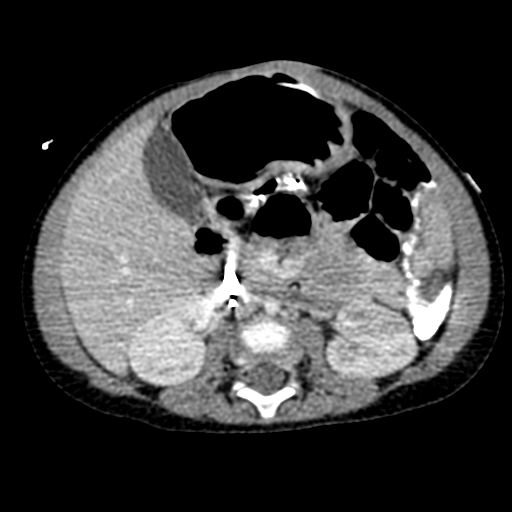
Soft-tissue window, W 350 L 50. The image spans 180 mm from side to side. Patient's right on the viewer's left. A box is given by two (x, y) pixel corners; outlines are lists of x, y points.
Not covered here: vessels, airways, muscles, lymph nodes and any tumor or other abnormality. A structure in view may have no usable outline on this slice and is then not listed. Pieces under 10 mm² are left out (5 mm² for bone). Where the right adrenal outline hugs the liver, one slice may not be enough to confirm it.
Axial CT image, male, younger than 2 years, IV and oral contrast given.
On this slice:
| Organ or tissue | Where |
|---|---|
| Liver | outline (155, 116) (157, 119) (141, 145) (139, 175) (153, 202) (188, 225) (190, 254) (203, 271) (208, 288) (202, 293) (191, 293) (171, 301) (144, 319) (127, 341) (127, 372) (120, 376) (105, 368) (88, 351) (75, 329) (61, 279) (62, 238) (72, 201) (89, 169) (124, 134) |
| Gallbladder | outline (155, 130) (162, 130) (168, 134) (190, 169) (191, 183) (199, 204) (196, 215) (190, 219) (180, 217) (165, 209) (154, 198) (144, 179) (141, 168) (142, 152) (148, 136) |
| Spleen | outline (430, 193) (440, 196) (447, 208) (453, 241) (453, 264) (443, 274) (440, 288) (433, 293) (428, 289) (428, 280) (416, 277) (411, 268) (413, 254) (423, 242) (422, 202) (425, 196) |
| Stomach | outline (265, 71) (297, 76) (342, 108) (347, 123) (347, 141) (342, 154) (316, 174) (283, 167) (253, 185) (239, 188) (205, 181) (194, 171) (174, 139) (168, 115) (179, 103) (224, 80) |
| Pancreas | (239, 239)-(277, 291) |
| Duodenum | outline (212, 193) (238, 194) (245, 198) (248, 205) (243, 224) (236, 231) (235, 265) (242, 288) (238, 294) (228, 298) (216, 295) (207, 271) (195, 258) (192, 248) (192, 227) (201, 212) (201, 198); (278, 278)-(309, 308) |
| Small intestine | outline (380, 150) (404, 157) (417, 175) (409, 197) (411, 230) (401, 241) (395, 262) (406, 282) (405, 305) (397, 309) (371, 299) (352, 297) (341, 304) (331, 318) (315, 317) (308, 309) (312, 296) (310, 284) (292, 273) (292, 261) (277, 253) (275, 241) (253, 235) (248, 224) (262, 204) (278, 192) (299, 194) (315, 207) (314, 194) (318, 182) (341, 157) (351, 152) (361, 160) (371, 161) |
| Large intestine | outline (281, 172) (294, 172) (298, 174) (307, 184) (308, 190) (305, 193) (299, 193) (288, 189) (281, 189) (269, 195) (252, 212) (250, 212) (251, 203) (245, 195) (245, 192) (262, 183) (275, 174); outline (355, 108) (373, 113) (395, 130) (422, 158) (434, 179) (433, 186) (419, 199) (418, 227) (409, 254) (409, 271) (419, 282) (414, 292) (427, 300) (434, 301) (449, 279) (452, 280) (452, 288) (438, 328) (426, 339) (417, 337) (413, 331) (407, 303) (409, 282) (401, 265) (403, 243) (413, 230) (414, 212) (411, 199) (418, 186) (418, 172) (411, 161) (399, 152) (378, 149) (370, 159) (365, 159) (354, 150) (349, 116) |
| Right kidney | outline (191, 296) (205, 297) (212, 304) (207, 324) (200, 331) (204, 341) (204, 358) (199, 371) (186, 381) (167, 385) (142, 379) (135, 373) (129, 360) (129, 345) (134, 334) (157, 313) (178, 300) |
| Left kidney | outline (351, 300) (364, 300) (384, 306) (404, 319) (416, 344) (415, 355) (408, 363) (385, 375) (373, 377) (341, 373) (330, 365) (326, 348) (331, 340) (344, 332) (337, 315) (341, 307) |
| Bones | outline (291, 376) (293, 376) (299, 384) (298, 391) (283, 399) (276, 406) (273, 414) (268, 417) (264, 417) (258, 407) (252, 401) (238, 395) (238, 390) (234, 388) (236, 384) (240, 383) (245, 388) (253, 390) (263, 396) (270, 396) (282, 390); (243, 323)-(286, 351) |
| Skin surface | outline (272, 60) (292, 60) (328, 68) (384, 95) (421, 124) (475, 183) (497, 235) (505, 282) (503, 316) (489, 356) (461, 389) (431, 405) (368, 421) (293, 431) (167, 431) (108, 415) (76, 401) (63, 392) (42, 368) (28, 339) (22, 315) (20, 280) (24, 252) (36, 217) (48, 195) (86, 142) (139, 98) (173, 82) |